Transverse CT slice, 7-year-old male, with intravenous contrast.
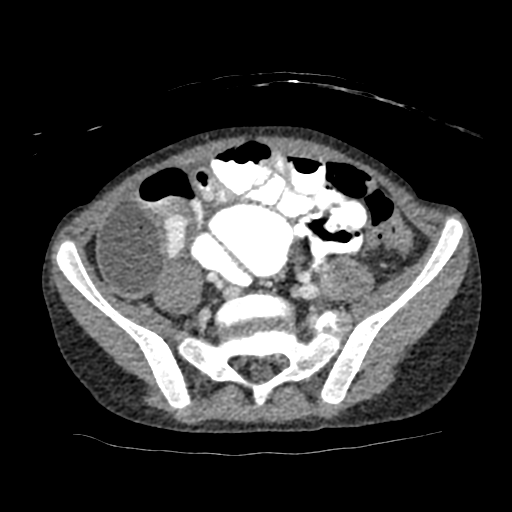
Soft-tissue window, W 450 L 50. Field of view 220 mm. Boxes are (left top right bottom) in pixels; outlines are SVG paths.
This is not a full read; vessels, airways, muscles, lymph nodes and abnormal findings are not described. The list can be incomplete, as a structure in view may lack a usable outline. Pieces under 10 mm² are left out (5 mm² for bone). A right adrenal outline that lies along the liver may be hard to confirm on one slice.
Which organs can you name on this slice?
Small intestine and large intestine.
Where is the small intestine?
Outline M248 139L322 158L325 162L323 179L339 194L357 200L365 212L367 220L361 228L360 249L333 252L319 269L296 263L271 278L256 279L250 287L229 283L218 272L205 270L196 260L168 261L160 225L136 199L134 188L142 179L162 168L202 158Z; 41.8 cm².
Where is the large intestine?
Outline M121 199L133 200L150 213L159 228L163 247V267L159 278L153 288L137 300H129L117 294L102 276L97 262V242L101 226L111 207Z; outline M329 161L346 162L360 167L386 190L409 226L412 246L407 253L397 254L382 243H379L373 250L362 249L365 243L364 227L370 217L361 201L341 193L326 179V164Z; 16.6 cm².
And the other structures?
Bones: outline M66 241L72 242L75 246L88 277L100 295L122 316L154 332L166 343L183 378L189 397L187 405L179 408L169 403L139 344L78 290L60 269L56 256L60 246Z; outline M329 311L337 318L335 323L339 330L332 335L339 339L338 348L309 376L299 380L289 379L275 385L261 404L256 401L252 386L269 381L287 368L290 360L285 354L231 355L227 364L246 382L243 383L230 379H213L179 350L186 338L218 347L233 338L272 330L292 334L297 342L307 345L318 334L313 318L317 319Z; (217 294 288 325); outline M451 218L461 224L462 233L447 261L378 330L343 398L337 403L324 401L321 392L350 334L359 323L389 306L413 283L431 257L446 222Z
Skin surface: outline M271 126L301 127L331 136L388 168L422 196L454 209L463 217L477 249L481 305L473 348L460 377L451 390L428 410L407 419L363 427L300 432L186 433L151 427L113 413L101 405L72 372L52 330L44 300L42 272L54 231L71 211L121 172L175 142L212 130Z